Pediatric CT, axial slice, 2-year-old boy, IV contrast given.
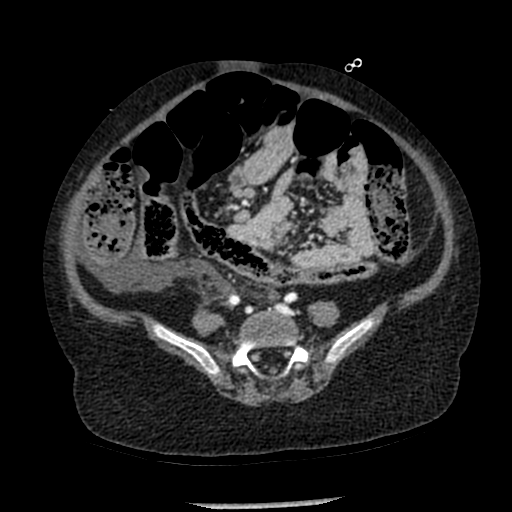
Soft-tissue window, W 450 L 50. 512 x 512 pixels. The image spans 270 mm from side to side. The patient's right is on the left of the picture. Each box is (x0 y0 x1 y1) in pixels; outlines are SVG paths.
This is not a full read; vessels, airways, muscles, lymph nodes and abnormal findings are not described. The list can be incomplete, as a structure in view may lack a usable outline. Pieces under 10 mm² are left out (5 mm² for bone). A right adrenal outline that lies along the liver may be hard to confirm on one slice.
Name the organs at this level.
Small intestine and large intestine.
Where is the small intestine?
Outline M231 69L261 73L275 83L295 89L304 99L319 97L348 113L351 118L349 135L362 146L366 163V178L360 189L363 217L374 249L370 256L326 267H294L289 262L291 256L303 249H320L324 245L327 235L318 222L329 206L343 201L342 192L325 179L294 180L285 189L283 194L295 205L287 217L296 227L273 252L232 237L227 226L245 223L261 209L277 178L289 167L290 160L263 185L228 186V173L262 144L260 136L248 144L238 119L205 89L208 79Z.
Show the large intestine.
Outline M197 88L235 119L242 133L236 160L212 174L194 191L201 217L284 267L337 268L371 261L377 264L374 274L338 284L277 287L241 275L205 257L190 238L178 207V196L186 173L185 153L176 182L167 184L162 190L175 206L179 254L162 260H138L106 266H99L91 259L83 231L84 196L90 174L109 153L129 145L137 133L151 122L161 120L172 106Z; outline M356 118L371 120L384 129L397 143L403 155L410 241L408 256L400 263H392L378 256L366 221L362 184L368 176L367 159L363 145L350 132L351 123Z.
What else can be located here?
- Bones: outline M155 326H160L169 332L203 348L211 356L218 370L215 373H211L204 369L200 362L191 353L184 350L179 345L159 336L155 331Z; (232 342 255 371); outline M297 347H300L307 352V359L305 361H294L291 364L289 371L285 375L279 376L289 364L291 357Z; outline M367 320L371 322V325L362 336L344 349L335 361H327L326 357L336 340Z
- Skin surface: outline M208 61L308 63L346 72L405 115L454 173L469 204L477 233L480 291L475 324L461 361L455 396L447 409L433 421L403 433L355 445L211 458L161 455L123 447L98 437L82 421L74 401L71 369L54 334L44 295V237L54 199L78 152L116 105L164 72Z